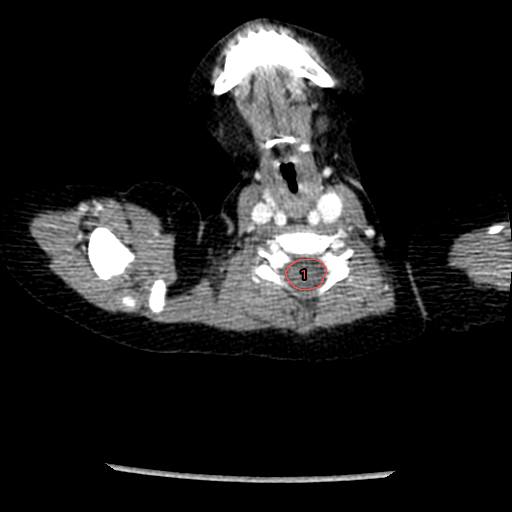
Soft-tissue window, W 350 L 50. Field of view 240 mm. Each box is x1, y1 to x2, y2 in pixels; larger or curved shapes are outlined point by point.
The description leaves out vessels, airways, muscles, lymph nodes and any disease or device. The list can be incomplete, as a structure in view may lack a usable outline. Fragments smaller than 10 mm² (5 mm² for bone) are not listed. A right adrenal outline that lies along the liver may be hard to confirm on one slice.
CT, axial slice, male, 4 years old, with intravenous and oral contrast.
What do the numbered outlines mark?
1: spinal canal
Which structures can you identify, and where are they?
- Spinal canal: x1=285 y1=259 x2=326 y2=289
- Bones: x1=88 y1=227 x2=133 y2=279; x1=123 y1=297 x2=133 y2=305; x1=149 y1=280 x2=165 y2=312; outline [261, 28, 266, 31, 273, 30, 279, 35, 284, 33, 306, 48, 307, 54, 330, 77, 332, 85, 321, 86, 304, 76, 295, 79, 289, 69, 278, 64, 267, 69, 257, 66, 239, 83, 222, 93, 216, 93, 214, 91, 215, 81, 224, 70, 227, 52, 231, 46, 239, 42, 239, 36, 244, 38, 249, 31, 257, 33]; outline [340, 231, 340, 234, 335, 239, 342, 245, 335, 248, 330, 243, 321, 252, 294, 253, 284, 250, 283, 252, 287, 256, 288, 261, 280, 267, 275, 269, 271, 268, 279, 276, 281, 282, 279, 284, 265, 279, 255, 272, 256, 268, 264, 264, 270, 268, 271, 267, 269, 260, 258, 252, 263, 250, 271, 255, 273, 252, 269, 242, 276, 236, 296, 232, 309, 232, 319, 236, 323, 235, 330, 237, 336, 235]; x1=266 y1=136 x2=295 y2=147; x1=300 y1=144 x2=308 y2=151; outline [347, 250, 352, 251, 351, 255, 345, 260, 346, 266, 348, 268, 347, 275, 335, 282, 324, 291, 320, 292, 320, 288, 328, 279, 330, 273, 322, 258, 327, 253, 339, 256]
- Skin surface: outline [260, 18, 281, 20, 330, 36, 343, 44, 357, 60, 363, 73, 365, 93, 354, 134, 355, 155, 381, 226, 392, 240, 406, 240, 424, 219, 448, 206, 496, 199, 509, 209, 510, 302, 496, 320, 462, 332, 428, 332, 367, 355, 342, 360, 289, 361, 157, 353, 108, 340, 52, 311, 28, 294, 1, 266, 1, 212, 15, 197, 36, 188, 69, 183, 122, 188, 141, 182, 162, 182, 184, 191, 204, 208, 219, 204, 232, 185, 233, 173, 219, 147, 191, 113, 187, 101, 188, 83, 197, 64, 216, 42, 239, 25]